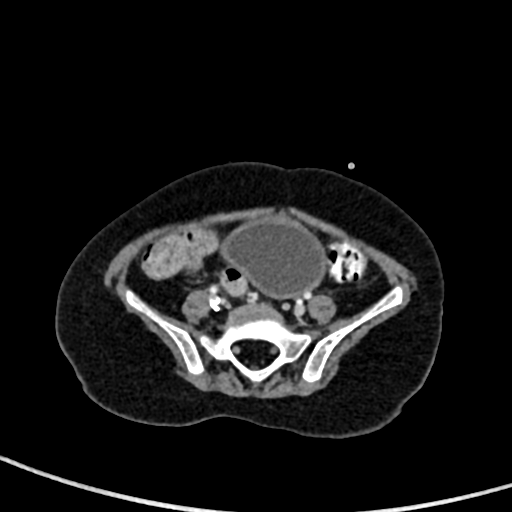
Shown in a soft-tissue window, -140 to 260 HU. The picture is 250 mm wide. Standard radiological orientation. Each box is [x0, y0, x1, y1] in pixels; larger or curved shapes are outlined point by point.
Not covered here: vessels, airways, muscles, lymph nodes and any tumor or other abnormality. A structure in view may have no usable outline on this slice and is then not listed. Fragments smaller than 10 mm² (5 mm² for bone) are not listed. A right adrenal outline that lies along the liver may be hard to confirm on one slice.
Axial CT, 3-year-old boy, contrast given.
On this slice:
- Large intestine: outline 196,225 212,229 218,240 218,249 215,253 205,257 204,268 188,275 182,271 165,280 149,278 142,269 142,252 148,242 169,230; [219, 265, 247, 296]; [326, 241, 367, 284]
- Urinary bladder: outline 269,215 298,222 317,238 323,248 325,269 320,281 294,297 277,299 265,294 220,252 220,245 226,236 244,224
- Skeleton: outline 128,291 131,292 146,308 157,317 187,333 195,346 195,349 201,362 203,368 201,372 195,374 188,369 184,356 175,340 157,321 154,320 144,311 137,309 128,302 126,298 126,293; outline 260,320 277,322 290,333 307,335 310,340 293,360 283,363 259,381 251,379 229,359 216,358 200,340 203,336 212,345 215,345 229,328 with a hole 246,338 262,339 274,343 279,348 280,353 265,368 260,370 246,368 230,350 233,342; outline 396,287 399,287 402,291 401,302 363,321 345,334 332,348 326,358 319,378 312,382 307,381 303,377 303,373 306,364 318,342 330,334 359,320
- Outer skin contour: outline 227,161 259,161 348,173 398,204 433,244 444,278 437,352 423,384 385,426 364,435 341,439 305,437 231,418 185,426 156,426 111,413 94,402 82,388 60,347 55,328 58,292 71,263 99,230 148,194 189,172